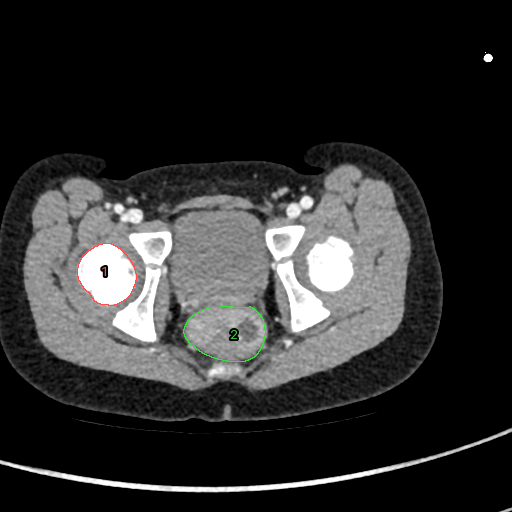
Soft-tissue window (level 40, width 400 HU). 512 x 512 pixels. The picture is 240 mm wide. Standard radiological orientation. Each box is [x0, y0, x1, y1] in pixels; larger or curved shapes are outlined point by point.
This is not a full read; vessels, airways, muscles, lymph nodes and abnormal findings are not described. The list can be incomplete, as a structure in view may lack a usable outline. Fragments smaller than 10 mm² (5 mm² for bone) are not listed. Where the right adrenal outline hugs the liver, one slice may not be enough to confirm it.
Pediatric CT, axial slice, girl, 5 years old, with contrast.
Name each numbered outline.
1: right proximal femur
2: rectum
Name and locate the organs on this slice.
Urinary bladder: outline 204,210 246,211 257,218 268,257 267,276 257,300 245,304 214,305 194,297 186,300 179,297 172,271 175,223 184,214
Rectum: outline 220,306 250,306 260,314 265,335 263,344 254,357 245,361 217,359 202,353 185,338 183,329 192,315 209,307
Right proximal femur: outline 102,243 111,243 120,248 132,262 136,273 135,284 130,295 114,305 100,304 94,301 83,288 77,276 77,267 81,257 94,246
Left proximal femur: outline 324,238 334,238 343,242 350,249 354,259 354,269 350,281 346,286 337,291 325,291 318,288 311,281 307,271 306,262 309,252
Other bones: outline 143,232 167,232 171,237 171,247 167,255 159,265 152,264 150,266 159,270 152,311 155,337 151,341 134,337 117,327 113,322 118,312 135,300 143,289 148,265 130,240 131,235; outline 285,226 300,226 303,229 303,234 295,248 289,255 277,259 268,247 266,242 266,233 273,228; outline 288,261 293,266 295,278 299,284 311,292 328,312 327,316 320,321 298,331 294,330 292,327 288,294 277,271 279,264
Skin surface: outline 333,141 371,146 401,164 419,189 433,232 443,287 441,318 433,344 422,363 394,388 358,403 288,419 245,423 164,423 95,413 60,403 30,385 1,355 1,205 20,175 35,162 54,154 83,153 95,157 119,176 197,162 259,160 296,165 316,146